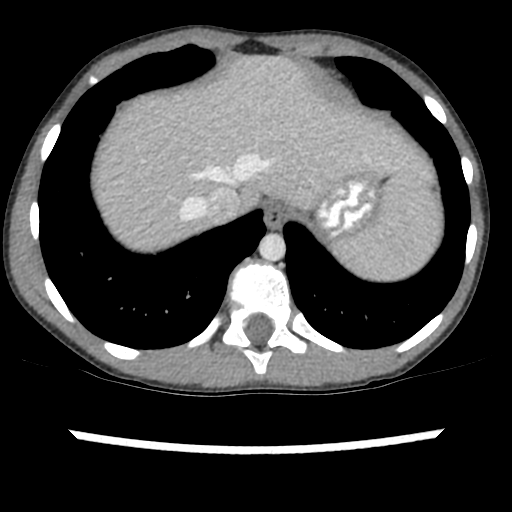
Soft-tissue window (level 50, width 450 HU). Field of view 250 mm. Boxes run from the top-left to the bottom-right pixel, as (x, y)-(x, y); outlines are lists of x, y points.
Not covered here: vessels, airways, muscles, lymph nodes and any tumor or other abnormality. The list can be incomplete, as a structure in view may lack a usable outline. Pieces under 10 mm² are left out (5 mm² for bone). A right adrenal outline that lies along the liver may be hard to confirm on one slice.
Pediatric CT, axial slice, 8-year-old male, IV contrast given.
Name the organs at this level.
Right lung, liver, spinal canal, esophagus, left lung, stomach and spleen.
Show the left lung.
Outline (338, 58) (363, 58) (376, 62) (388, 68) (419, 97) (445, 129) (457, 151) (469, 200) (463, 266) (453, 294) (441, 310) (414, 333) (378, 347) (343, 345) (310, 324) (292, 294) (286, 267) (288, 246) (284, 228) (290, 223) (298, 224) (342, 270) (356, 280) (389, 286) (415, 278) (436, 257) (446, 237) (446, 206) (434, 156) (392, 109) (369, 105) (362, 100) (354, 82) (336, 64); 42.9 cm².
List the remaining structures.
Right lung: outline (188, 45) (209, 52) (213, 62) (188, 79) (138, 91) (116, 103) (108, 121) (97, 134) (91, 152) (87, 171) (89, 199) (110, 240) (128, 254) (143, 258) (159, 258) (253, 212) (260, 212) (265, 231) (255, 248) (227, 275) (225, 291) (216, 312) (196, 335) (166, 347) (131, 347) (93, 333) (74, 314) (54, 284) (40, 244) (40, 181) (65, 120) (91, 88) (135, 60); 65.0 cm²
Liver: outline (251, 56) (276, 56) (290, 61) (301, 69) (317, 94) (399, 135) (430, 166) (433, 182) (402, 173) (385, 176) (351, 171) (338, 179) (312, 208) (301, 208) (261, 192) (255, 204) (245, 212) (240, 206) (241, 196) (231, 186) (223, 185) (206, 194) (207, 227) (155, 249) (129, 245) (108, 225) (94, 189) (96, 159) (116, 118) (127, 106) (143, 98) (200, 88) (236, 60); 85.7 cm²
Spinal canal: (246, 315)-(272, 344)
Esophagus: (264, 201)-(288, 229); 1.4 cm²
Stomach: outline (352, 173) (380, 176) (381, 183) (376, 212) (374, 217) (364, 226) (330, 241) (314, 222) (313, 215) (323, 197) (340, 180); 7.5 cm²
Spleen: outline (398, 175) (427, 184) (436, 192) (441, 205) (441, 236) (429, 258) (413, 273) (394, 280) (374, 280) (347, 268) (335, 256) (333, 245) (364, 228) (377, 216) (385, 182); 17.7 cm²
Bones: (30, 204)-(39, 236); (42, 126)-(59, 157); (45, 280)-(71, 320); (105, 343)-(137, 359); (190, 320)-(218, 346); outline (250, 264) (268, 265) (283, 275) (289, 300) (287, 328) (291, 332) (292, 321) (299, 314) (314, 330) (339, 345) (341, 349) (326, 349) (297, 333) (295, 335) (305, 344) (303, 352) (296, 353) (280, 345) (272, 347) (268, 342) (275, 329) (273, 320) (263, 312) (253, 312) (243, 321) (243, 331) (249, 342) (247, 348) (256, 353) (270, 354) (265, 370) (258, 373) (244, 348) (224, 341) (232, 313) (240, 307) (231, 296) (234, 278) (241, 268); outline (437, 316) (439, 316) (441, 320) (437, 327) (429, 335) (408, 349) (402, 351) (398, 349) (403, 343); (425, 97)-(445, 121); (462, 158)-(472, 181); (466, 226)-(477, 259)
Skin surface: outline (193, 25) (257, 32) (323, 29) (359, 36) (381, 44) (415, 64) (453, 109) (481, 165) (488, 208) (487, 243) (477, 282) (461, 318) (448, 336) (408, 371) (362, 387) (330, 393) (253, 391) (194, 395) (164, 391) (96, 368) (39, 324) (14, 295) (1, 270) (1, 215) (38, 126) (70, 83) (105, 51) (147, 34)